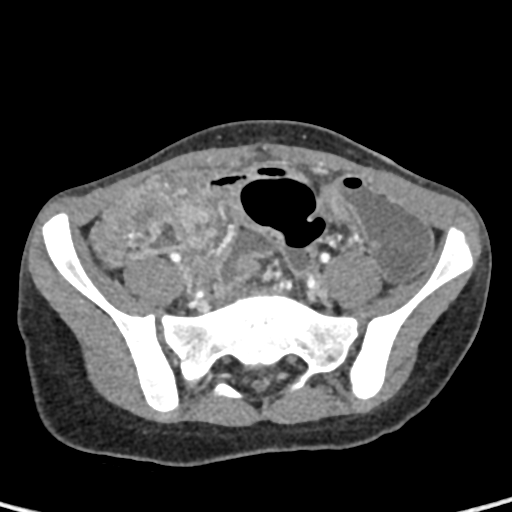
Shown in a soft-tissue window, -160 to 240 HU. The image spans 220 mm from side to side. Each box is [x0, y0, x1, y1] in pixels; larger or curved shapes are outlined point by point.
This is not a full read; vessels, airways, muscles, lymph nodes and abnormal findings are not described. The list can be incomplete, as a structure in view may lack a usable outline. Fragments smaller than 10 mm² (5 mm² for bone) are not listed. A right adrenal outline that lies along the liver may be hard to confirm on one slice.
Axial CT image, boy, 6 years old, with contrast.
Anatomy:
Large bowel: outline 116,202 121,204 123,210 127,241 124,258 121,264 115,268 111,268 104,264 96,255 90,240 90,233 105,210; outline 272,176 299,178 317,195 318,209 327,220 327,227 312,245 313,263 306,274 298,276 283,253 277,250 259,257 259,269 225,293 218,284 216,268 234,235 232,208 237,191 251,179; outline 342,175 363,178 428,223 434,236 434,248 429,262 419,273 396,283 388,281 381,274 369,255 353,213 334,192 334,181
Small bowel: outline 258,162 286,164 304,173 309,181 295,175 251,177 238,185 233,203 227,204 219,199 211,203 217,232 202,248 158,254 149,254 140,248 147,233 132,231 128,227 122,203 123,197 138,185 157,174 173,170 238,170; outline 328,184 330,185 331,191 349,212 350,220 348,222 331,221 320,210 320,188
Bone: outline 62,213 67,216 79,263 105,300 131,316 153,315 155,336 175,383 177,405 173,409 160,411 148,403 130,349 112,317 71,284 52,261 42,228 51,218; outline 255,296 282,296 325,316 353,318 357,323 357,335 337,366 329,371 312,373 298,388 293,386 309,366 296,353 286,353 267,364 247,364 226,353 216,358 203,375 187,379 182,372 182,359 166,341 162,318 165,315 196,317; [215, 383, 240, 397]; outline 451,228 463,234 472,258 471,266 441,284 412,309 392,342 380,388 368,398 358,397 353,391 350,373 362,349 368,324 374,318 390,314 404,306 426,284 440,259
Body surface (skin): outline 257,119 299,121 337,132 452,189 474,207 489,239 491,271 483,316 465,356 442,390 416,416 396,430 356,447 266,453 201,466 173,467 95,455 62,443 47,430 38,415 17,320 20,263 36,216 60,192 129,166 194,132 227,122